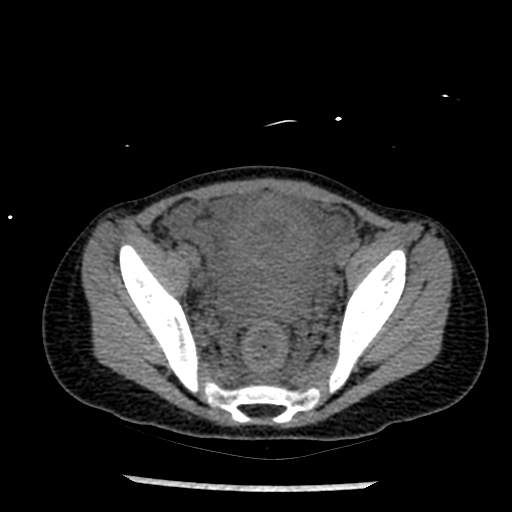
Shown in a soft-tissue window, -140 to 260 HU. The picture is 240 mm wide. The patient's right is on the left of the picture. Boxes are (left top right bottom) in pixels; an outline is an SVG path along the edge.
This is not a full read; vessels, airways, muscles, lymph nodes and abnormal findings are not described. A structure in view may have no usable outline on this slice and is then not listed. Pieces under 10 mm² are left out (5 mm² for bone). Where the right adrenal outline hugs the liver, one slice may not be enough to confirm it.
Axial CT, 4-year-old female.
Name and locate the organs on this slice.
- Small intestine: (164 200 200 225); 1.5 cm²
- Urinary bladder: outline M257 192H273L282 196L306 215L315 230L313 257L301 274L287 283L269 284L240 274L224 250L223 228L231 209L242 198Z; 14.9 cm²
- Rectum: (241 321 288 375); 4.6 cm²
- Uterus and cervix: (252 289 301 321); 2.8 cm²
- Bones: outline M126 245L135 251L159 284L181 307L195 347V391L187 387L170 366L163 349L125 286L120 268V251Z; outline M209 383L214 384L226 392L238 391L249 387L267 386L302 395L313 388L318 391V397L310 408L298 410L289 420L283 422H277L274 418L287 409L286 405L268 402L240 403L235 407L248 420L238 421L232 417L229 411L219 406H213L208 401L206 386Z; outline M395 250H400L405 258V278L399 299L380 329L356 358L345 380L331 391L330 377L338 362L340 334L348 302L367 275Z
- Skin surface: outline M256 164L289 166L322 174L381 204L428 216L453 235L467 255L481 286L489 326L487 353L481 372L473 386L456 403L372 435L345 441H216L125 421L75 399L58 382L44 351L42 312L52 277L78 235L101 212L116 204L145 196L197 174Z